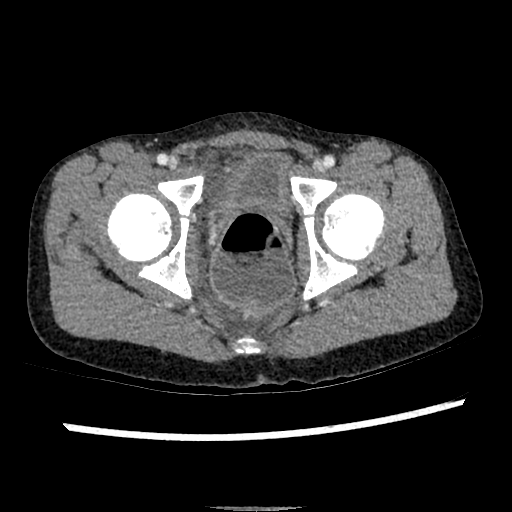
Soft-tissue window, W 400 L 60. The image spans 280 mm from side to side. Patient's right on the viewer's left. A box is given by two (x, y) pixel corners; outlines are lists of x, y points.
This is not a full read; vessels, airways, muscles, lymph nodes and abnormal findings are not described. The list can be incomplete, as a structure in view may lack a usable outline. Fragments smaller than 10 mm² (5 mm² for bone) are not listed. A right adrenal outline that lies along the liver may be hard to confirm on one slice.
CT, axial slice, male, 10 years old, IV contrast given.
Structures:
- Urinary bladder: outline (254, 151) (281, 151) (292, 155) (293, 162) (286, 172) (289, 196) (283, 204) (278, 206) (240, 206) (230, 199) (229, 188) (232, 178) (244, 159)
- Rectum: outline (246, 211) (266, 214) (274, 221) (296, 274) (296, 288) (291, 300) (281, 310) (265, 317) (247, 317) (227, 308) (217, 297) (208, 274) (210, 254) (220, 236) (235, 216)
- Right femoral head: outline (132, 193) (145, 193) (153, 196) (164, 206) (171, 218) (171, 238) (168, 246) (161, 254) (144, 262) (132, 261) (123, 257) (108, 236) (108, 218) (113, 206) (118, 200)
- Left femoral head: outline (349, 193) (363, 194) (376, 201) (385, 222) (383, 233) (372, 252) (367, 257) (358, 260) (349, 260) (336, 255) (322, 235) (325, 210) (336, 199)
- Other bones: outline (200, 175) (203, 178) (200, 198) (190, 208) (190, 212) (186, 216) (189, 224) (184, 265) (191, 295) (189, 298) (183, 298) (138, 274) (143, 267) (167, 256) (180, 238) (180, 218) (183, 216) (178, 211) (177, 206) (158, 189) (158, 184); outline (244, 338) (250, 338) (260, 342) (262, 347) (261, 349) (257, 352) (250, 353) (244, 351) (236, 351) (236, 342); outline (298, 176) (335, 182) (335, 189) (316, 205) (311, 215) (314, 218) (314, 235) (320, 247) (327, 254) (340, 262) (351, 264) (357, 270) (352, 276) (307, 299) (304, 299) (303, 293) (310, 273) (310, 254) (304, 219) (311, 215) (304, 214) (300, 203) (293, 197) (290, 179)
- Outer skin contour: outline (249, 111) (275, 114) (322, 130) (384, 138) (425, 159) (447, 189) (477, 272) (482, 301) (475, 324) (464, 334) (431, 351) (361, 375) (321, 383) (247, 389) (184, 387) (135, 379) (84, 365) (49, 349) (32, 326) (26, 295) (30, 216) (36, 192) (48, 171) (73, 152) (107, 138) (164, 132) (213, 116)